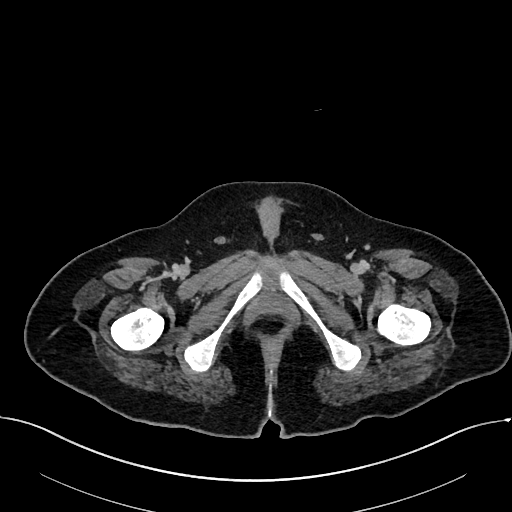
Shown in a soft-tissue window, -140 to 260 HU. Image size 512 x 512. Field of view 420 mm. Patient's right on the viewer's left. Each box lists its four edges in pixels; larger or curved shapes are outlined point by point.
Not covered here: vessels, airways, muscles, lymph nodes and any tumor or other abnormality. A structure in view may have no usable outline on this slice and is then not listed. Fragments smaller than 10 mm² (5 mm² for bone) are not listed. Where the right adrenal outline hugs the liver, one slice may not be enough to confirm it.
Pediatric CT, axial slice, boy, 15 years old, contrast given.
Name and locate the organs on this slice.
The right proximal femur is at left=110, top=307, right=164, bottom=350. Left proximal femur: left=375, top=304, right=431, bottom=345. Other bones at outline (255, 274) (258, 274) (261, 278) (259, 289) (230, 318) (224, 326) (215, 344) (209, 366) (203, 371) (192, 369) (184, 357) (184, 352) (189, 346) (192, 346) (205, 339) (220, 327) (234, 306) (240, 292); outline (283, 273) (289, 275) (305, 296) (323, 325) (334, 335) (356, 346) (359, 349) (361, 357) (351, 369) (342, 369) (336, 365) (332, 351) (318, 323) (283, 289) (280, 278) (281, 274). Outer skin contour at outline (231, 182) (314, 184) (338, 194) (370, 216) (422, 230) (444, 240) (473, 261) (499, 297) (510, 318) (510, 360) (488, 375) (460, 383) (394, 417) (370, 417) (348, 429) (311, 437) (286, 437) (269, 424) (252, 439) (216, 437) (179, 427) (159, 427) (134, 421) (57, 381) (32, 360) (24, 343) (28, 313) (48, 281) (65, 264) (129, 232) (163, 224) (204, 192).